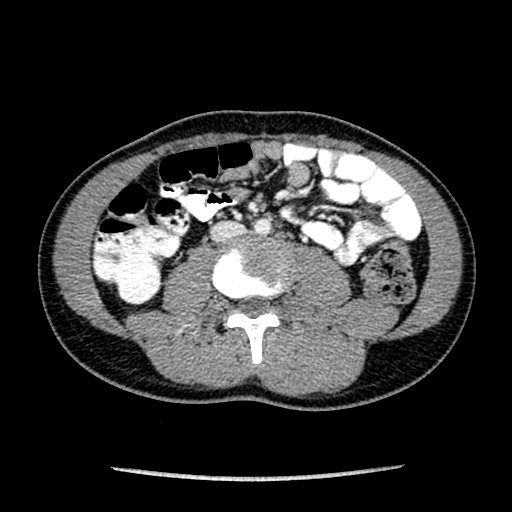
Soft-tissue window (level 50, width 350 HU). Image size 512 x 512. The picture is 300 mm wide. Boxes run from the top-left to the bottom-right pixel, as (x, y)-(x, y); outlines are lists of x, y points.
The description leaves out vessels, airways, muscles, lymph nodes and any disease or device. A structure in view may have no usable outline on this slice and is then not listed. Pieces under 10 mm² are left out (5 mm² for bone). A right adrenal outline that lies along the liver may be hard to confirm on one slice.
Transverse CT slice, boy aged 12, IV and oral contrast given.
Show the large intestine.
Outline (132, 182) (140, 182) (146, 187) (149, 193) (146, 210) (149, 213) (158, 199) (172, 198) (183, 204) (190, 218) (179, 247) (161, 266) (161, 284) (157, 292) (139, 305) (123, 301) (113, 283) (95, 276) (92, 265) (93, 241) (100, 220) (113, 198); outline (395, 238) (405, 243) (408, 248) (415, 284) (415, 296) (407, 303) (387, 303) (373, 300) (365, 294) (362, 286) (361, 271) (365, 263) (381, 247).
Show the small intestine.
Outline (262, 140) (347, 150) (368, 158) (409, 194) (419, 213) (419, 234) (412, 241) (398, 236) (375, 241) (351, 266) (343, 268) (332, 250) (285, 221) (280, 208) (288, 203) (302, 218) (331, 223) (344, 236) (359, 220) (367, 219) (378, 226) (386, 223) (381, 216) (382, 208) (364, 197) (350, 206) (328, 200) (320, 188) (321, 175) (315, 159) (305, 162) (310, 167) (311, 177) (306, 185) (299, 188) (289, 185) (283, 161) (269, 157) (261, 161) (261, 171) (254, 177) (221, 184) (206, 183) (211, 190) (244, 186) (254, 191) (244, 202) (222, 207) (205, 222) (192, 216) (178, 198) (159, 194) (157, 172) (163, 156) (233, 141).
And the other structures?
- Skeleton: outline (234, 249) (241, 256) (240, 264) (242, 272) (252, 278) (258, 278) (269, 288) (273, 288) (279, 283) (280, 286) (277, 292) (268, 295) (250, 294) (237, 298) (230, 297) (222, 293) (213, 283) (212, 278) (214, 268) (223, 255) (228, 254); outline (235, 313) (241, 313) (251, 319) (255, 319) (263, 314) (271, 313) (274, 314) (278, 319) (278, 325) (267, 326) (263, 331) (261, 344) (262, 358) (261, 361) (258, 363) (254, 363) (252, 361) (250, 340) (246, 331) (242, 327) (228, 327) (226, 324) (228, 318)
- Outer skin contour: outline (216, 110) (299, 110) (351, 122) (412, 155) (451, 193) (467, 221) (473, 241) (473, 298) (454, 345) (422, 379) (378, 401) (334, 411) (300, 411) (255, 401) (176, 403) (151, 399) (116, 387) (86, 370) (64, 349) (46, 317) (37, 275) (40, 238) (55, 203) (86, 168) (106, 154) (166, 124)